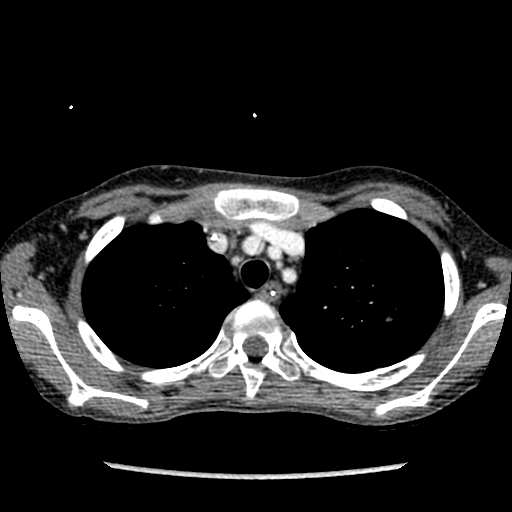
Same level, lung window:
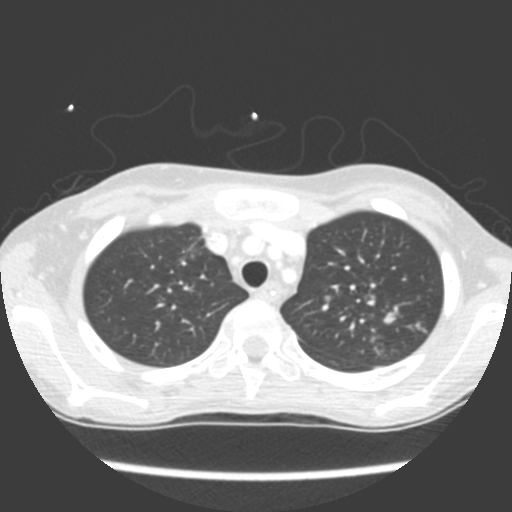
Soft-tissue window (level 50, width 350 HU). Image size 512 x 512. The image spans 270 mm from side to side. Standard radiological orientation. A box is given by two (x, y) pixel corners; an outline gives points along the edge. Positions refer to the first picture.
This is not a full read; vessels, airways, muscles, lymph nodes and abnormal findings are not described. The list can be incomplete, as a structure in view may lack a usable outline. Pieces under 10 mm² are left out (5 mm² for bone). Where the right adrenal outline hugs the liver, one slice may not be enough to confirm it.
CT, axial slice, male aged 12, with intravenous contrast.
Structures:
Right lung: outline (186, 222) (192, 222) (201, 229) (206, 247) (225, 259) (233, 281) (247, 291) (248, 297) (226, 313) (215, 338) (196, 357) (169, 367) (131, 361) (113, 351) (90, 324) (82, 300) (86, 273) (94, 259) (123, 232) (166, 224) (178, 226). Vertebral canal: (244, 336)-(266, 355). Esophagus: (261, 281)-(281, 301). Left lung at outline (355, 210) (373, 210) (398, 218) (430, 242) (441, 265) (443, 306) (432, 331) (410, 355) (389, 365) (350, 372) (332, 369) (313, 359) (300, 346) (298, 336) (282, 317) (280, 307) (296, 292) (306, 256) (306, 235) (318, 225). Bone: outline (18, 305) (41, 310) (47, 316) (55, 344) (60, 355) (71, 370) (87, 386) (106, 392) (113, 392) (145, 400) (147, 402) (146, 406) (143, 407) (134, 402) (120, 398) (94, 395) (79, 405) (72, 403) (69, 400) (72, 392) (72, 382) (69, 375) (54, 353) (50, 343) (42, 331) (35, 324) (29, 321) (16, 320) (14, 318) (12, 311); outline (81, 321) (89, 326) (109, 350) (120, 366) (120, 370) (117, 371) (109, 368) (100, 362) (93, 355) (80, 334) (78, 325); outline (116, 217) (120, 217) (123, 219) (123, 225) (120, 231) (98, 252) (87, 260) (86, 252) (94, 236) (105, 224); outline (222, 330) (231, 340) (226, 346) (225, 350) (227, 352) (233, 347) (233, 338) (237, 332) (246, 334) (242, 342) (242, 350) (247, 360) (242, 365) (263, 375) (257, 390) (251, 397) (247, 394) (247, 384) (242, 370) (237, 363) (220, 376) (212, 376) (206, 366) (201, 371) (194, 370) (185, 377) (174, 381) (156, 383) (144, 379) (143, 375) (147, 372) (174, 368) (199, 357) (210, 348); (215, 189)-(297, 222); outline (257, 300) (267, 305) (272, 312) (273, 317) (269, 318) (265, 315) (262, 317) (255, 317) (248, 323) (244, 323) (241, 327) (237, 325) (235, 326) (235, 315) (237, 311) (249, 302); outline (275, 328) (283, 340) (288, 339) (293, 333) (298, 346) (310, 359) (325, 368) (343, 374) (362, 374) (388, 367) (413, 356) (423, 355) (423, 357) (405, 377) (375, 390) (350, 389) (312, 375) (306, 375) (298, 363) (296, 365) (299, 372) (297, 376) (294, 379) (286, 379) (262, 363) (269, 346) (266, 339) (258, 332) (271, 333); outline (375, 199) (386, 199) (393, 202) (404, 211) (406, 216) (403, 218) (376, 209) (372, 205) (372, 202); outline (488, 303) (499, 303) (503, 305) (504, 313) (502, 317) (496, 320) (494, 319) (487, 321) (472, 334) (455, 363) (431, 389) (427, 397) (428, 399) (423, 405) (401, 405) (388, 409) (383, 413) (377, 413) (376, 408) (379, 405) (398, 398) (413, 395) (424, 389) (439, 376) (464, 343) (479, 309); (442, 253)-(459, 314). The body surface (skin) is at outline (156, 164) (283, 176) (314, 175) (352, 166) (375, 165) (409, 172) (436, 186) (488, 233) (511, 249) (510, 302) (491, 355) (477, 382) (459, 399) (432, 415) (386, 426) (363, 426) (288, 412) (204, 413) (159, 423) (116, 424) (75, 417) (55, 408) (30, 376) (1, 301) (1, 241) (57, 202) (127, 170).